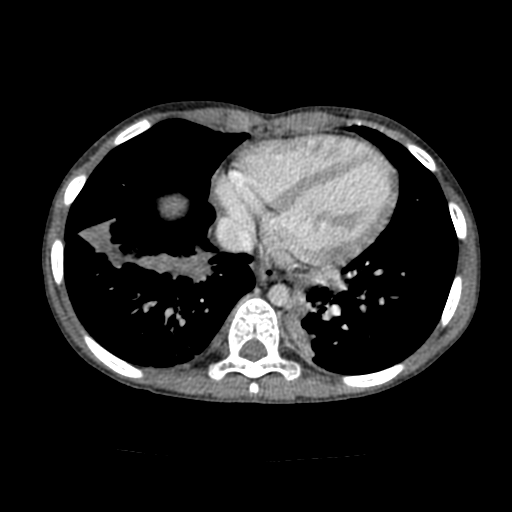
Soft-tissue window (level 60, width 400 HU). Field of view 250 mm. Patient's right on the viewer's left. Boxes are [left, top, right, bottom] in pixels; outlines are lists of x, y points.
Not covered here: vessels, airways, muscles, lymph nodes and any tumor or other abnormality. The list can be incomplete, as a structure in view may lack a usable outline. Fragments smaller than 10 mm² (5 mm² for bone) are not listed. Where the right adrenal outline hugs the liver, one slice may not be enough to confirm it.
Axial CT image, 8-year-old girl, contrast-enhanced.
On this slice:
Right lung: outline 165,120 186,120 213,132 245,136 219,162 209,178 205,200 215,216 205,237 213,248 205,249 195,243 191,253 174,255 162,249 144,253 137,246 124,251 121,248 124,243 112,238 112,227 119,222 115,216 83,227 75,234 117,270 125,264 134,264 160,275 167,274 174,281 180,276 188,278 193,285 205,285 210,276 223,275 216,269 218,264 212,261 215,256 221,253 246,254 250,258 247,265 254,283 234,303 198,353 192,350 189,359 172,365 141,365 107,349 76,313 64,273 66,223 74,201 106,156 with a hole 172,187 187,193 194,200 194,206 185,220 163,226 153,214 152,198 with a hole 176,296 180,298 178,303 186,324 180,328 171,318 164,327 163,310 173,304 with a hole 149,299 156,299 158,304 146,314 129,315; area 65.2 cm²
Liver: [159, 195, 187, 217]; area 1.3 cm²
Heart: outline 322,132 353,136 376,147 388,158 399,177 395,207 380,234 351,259 313,271 286,268 259,253 245,229 211,204 210,185 222,162 245,144 273,137; area 47.1 cm²
Vertebral canal: [241, 339, 265, 356]
Esophagus: [253, 260, 281, 286]; area 1.3 cm²
Left lung: outline 361,126 376,130 400,144 433,175 455,231 457,258 441,314 417,348 401,360 376,371 340,373 315,361 312,341 317,336 304,327 302,321 309,314 317,314 324,322 342,314 343,306 334,299 350,290 352,280 359,273 350,263 388,226 400,196 398,168 375,143 355,129 with a hole 365,288 368,291 364,302 369,307 364,316 357,308 360,301 355,297; [308, 288, 329, 300]; area 42.4 cm²
Bone: [51, 241, 62, 282]; [64, 176, 85, 203]; outline 87,337 115,357 135,368 140,373 140,375 138,377 126,376 106,365 90,349 86,342; [115, 120, 149, 143]; outline 253,298 259,298 267,303 276,316 277,353 280,358 292,360 300,366 299,374 293,379 287,379 276,370 256,377 247,376 239,371 227,371 219,379 215,379 209,374 212,366 230,355 228,336 236,312 242,304 with a hole 250,338 260,340 268,352 265,357 255,362 237,355 242,344; [250, 384, 257, 391]; outline 398,365 401,367 401,369 392,378 381,384 366,387 358,387 350,386 345,381 347,377 372,374; [408, 145, 434, 169]; outline 456,278 459,278 461,281 460,297 453,315 445,324 443,322 442,315 450,290; [450, 203, 466, 237]
Body surface (skin): outline 188,101 226,102 264,112 304,106 353,108 392,120 424,142 461,189 471,209 479,241 477,303 468,325 455,342 424,369 385,390 338,401 293,404 225,403 161,395 121,383 79,355 60,329 44,285 42,246 55,194 82,155 122,121 155,106